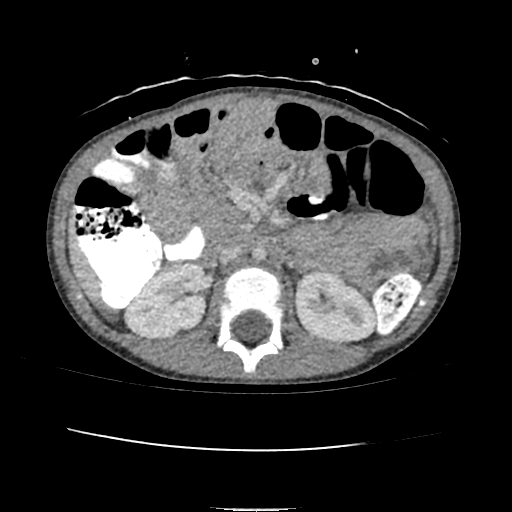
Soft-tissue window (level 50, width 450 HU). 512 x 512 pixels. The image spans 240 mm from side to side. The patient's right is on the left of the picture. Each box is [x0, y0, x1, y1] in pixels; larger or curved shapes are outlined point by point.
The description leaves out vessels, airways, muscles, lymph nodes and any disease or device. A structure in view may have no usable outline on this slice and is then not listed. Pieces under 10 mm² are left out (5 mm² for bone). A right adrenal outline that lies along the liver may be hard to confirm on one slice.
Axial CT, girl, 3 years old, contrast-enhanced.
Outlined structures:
| Label | Position |
|---|---|
| Spinal canal | outline 248,310 255,310 261,312 265,315 268,321 268,330 266,334 256,341 245,341 239,338 234,332 233,327 235,319 242,312 |
| Liver | outline 70,216 73,227 73,234 77,245 95,277 102,300 102,305 100,306 92,301 85,293 73,272 70,262 68,244 |
| Small intestine | outline 246,98 300,102 320,111 346,116 369,128 375,134 370,142 344,150 330,149 323,154 328,182 326,191 289,193 283,200 283,212 301,222 325,221 357,211 396,219 419,216 429,232 427,263 418,271 392,273 372,289 365,290 332,271 301,270 264,247 228,246 209,259 167,261 162,239 138,200 91,169 108,156 118,140 134,130 202,106 |
| Large intestine | outline 87,175 102,178 128,193 161,242 160,266 120,309 111,307 104,300 74,229 73,195 78,183; outline 377,139 400,146 421,170 426,196 418,211 407,216 391,216 356,209 318,220 298,219 285,211 286,199 292,194 324,194 329,190 326,153 366,146; outline 398,273 408,273 417,278 421,282 421,289 403,321 388,334 380,335 376,330 377,316 373,304 373,296 382,283 |
| Right kidney | outline 185,264 195,264 203,270 201,285 194,292 202,295 205,300 201,319 190,328 160,338 145,337 130,329 124,322 124,313 149,279 160,272 |
| Left kidney | outline 309,272 333,274 366,299 375,314 375,325 368,336 354,341 337,341 318,336 303,326 296,312 295,294 299,281 |
| Bones | outline 247,268 259,268 275,277 279,287 275,304 281,310 279,319 281,347 277,349 277,353 262,356 252,371 244,369 242,359 235,352 225,351 222,344 218,345 222,322 221,308 224,304 230,303 225,295 226,283 237,271 with a hole 248,308 259,309 273,322 269,341 251,351 232,340 229,332 230,320 |
| Skin surface | outline 235,84 275,85 322,94 377,116 424,144 437,157 449,177 460,223 459,257 449,292 433,320 413,342 365,373 334,382 274,386 215,385 166,379 129,363 95,341 74,320 56,289 46,245 48,211 56,184 75,153 106,130 202,92 |